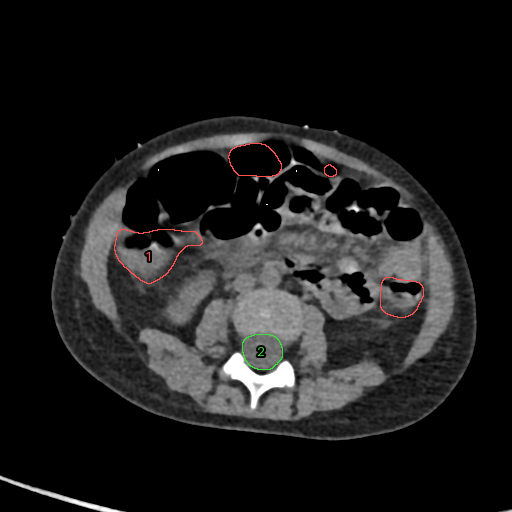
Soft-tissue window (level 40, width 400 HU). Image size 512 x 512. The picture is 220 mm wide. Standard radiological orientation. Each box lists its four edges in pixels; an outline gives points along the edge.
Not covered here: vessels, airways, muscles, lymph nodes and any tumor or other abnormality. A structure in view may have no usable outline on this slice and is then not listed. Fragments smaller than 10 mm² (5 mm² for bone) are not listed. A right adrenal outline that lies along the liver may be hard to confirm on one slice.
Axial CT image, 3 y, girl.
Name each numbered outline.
1: large intestine
2: spinal canal
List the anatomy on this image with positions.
The spinal canal is at outline (254, 334) (273, 335) (279, 340) (281, 344) (282, 357) (277, 364) (270, 369) (254, 368) (250, 366) (244, 358) (242, 352) (242, 342) (246, 337). The small intestine is at outline (267, 138) (284, 139) (305, 146) (323, 161) (322, 171) (328, 178) (346, 175) (364, 182) (389, 183) (400, 190) (424, 222) (420, 277) (413, 279) (387, 274) (379, 280) (377, 301) (369, 311) (354, 318) (334, 320) (314, 295) (304, 291) (293, 277) (275, 266) (223, 277) (222, 268) (202, 256) (204, 240) (196, 229) (157, 227) (139, 231) (122, 223) (122, 199) (132, 178) (150, 163) (170, 154) (211, 150) (222, 154) (238, 177) (278, 176) (283, 164) (277, 153) (263, 141). The large intestine is at outline (120, 229) (139, 233) (157, 229) (195, 231) (200, 236) (202, 243) (186, 246) (178, 254) (165, 275) (151, 283) (146, 283) (124, 267) (115, 254) (116, 234); outline (249, 143) (265, 144) (275, 153) (281, 163) (281, 169) (278, 174) (272, 176) (238, 175) (233, 170) (228, 158) (230, 150) (236, 146); left=324, top=164, right=336, bottom=176; outline (385, 277) (416, 281) (422, 285) (423, 296) (417, 309) (412, 314) (405, 317) (397, 317) (387, 314) (381, 309) (380, 288) (381, 282). Right kidney: outline (201, 269) (214, 270) (217, 274) (217, 282) (209, 294) (199, 304) (193, 317) (188, 323) (183, 326) (173, 325) (164, 315) (166, 302) (172, 292) (183, 281) (193, 272). Bones: outline (236, 353) (242, 357) (243, 363) (252, 372) (259, 376) (270, 374) (275, 371) (281, 363) (285, 361) (287, 362) (293, 371) (293, 384) (290, 386) (285, 384) (282, 386) (268, 388) (257, 397) (255, 406) (252, 407) (252, 394) (249, 388) (241, 380) (233, 378) (229, 373) (224, 371) (224, 366). Skin surface: outline (222, 116) (256, 117) (332, 130) (361, 140) (404, 167) (445, 212) (461, 242) (471, 273) (476, 334) (470, 360) (461, 378) (448, 396) (426, 416) (386, 433) (335, 440) (194, 425) (157, 415) (131, 403) (92, 376) (70, 353) (56, 326) (51, 287) (58, 251) (75, 211) (103, 173) (137, 146) (185, 124).